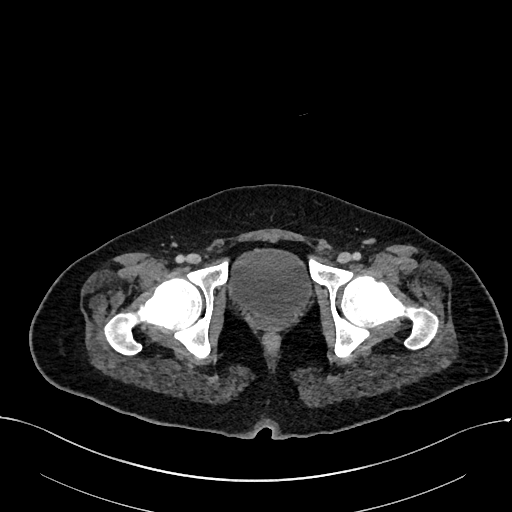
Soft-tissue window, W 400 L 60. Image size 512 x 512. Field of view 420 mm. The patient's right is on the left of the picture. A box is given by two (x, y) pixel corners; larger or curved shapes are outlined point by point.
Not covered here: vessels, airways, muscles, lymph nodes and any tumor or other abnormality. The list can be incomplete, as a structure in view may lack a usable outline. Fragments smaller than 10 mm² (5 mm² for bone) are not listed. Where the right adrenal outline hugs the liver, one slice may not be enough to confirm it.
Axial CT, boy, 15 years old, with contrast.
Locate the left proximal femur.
Outline (358, 276) (370, 276) (380, 280) (406, 306) (412, 308) (420, 306) (432, 312) (438, 319) (438, 326) (431, 342) (415, 350) (405, 347) (404, 341) (412, 332) (413, 321) (404, 315) (369, 328) (350, 322) (342, 311) (341, 303) (344, 288); about 23.8 cm² on this slice.
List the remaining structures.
Right proximal femur: outline (171, 278) (187, 280) (199, 291) (202, 308) (198, 319) (192, 325) (177, 330) (142, 321) (131, 328) (133, 339) (142, 346) (140, 352) (136, 355) (125, 355) (116, 351) (106, 339) (105, 324) (117, 314) (137, 311) (152, 296) (157, 286); about 24.7 cm² on this slice
Urinary bladder: outline (266, 247) (291, 252) (299, 257) (305, 266) (311, 281) (311, 293) (305, 306) (294, 315) (271, 315) (244, 308) (229, 293) (230, 273) (236, 259) (248, 250); about 31.2 cm² on this slice
Prostate: (251, 312)-(292, 330); about 3.6 cm² on this slice
Rectum: (262, 332)-(280, 350); about 2.0 cm² on this slice
Other bones: outline (223, 262) (227, 263) (227, 278) (224, 283) (217, 285) (213, 289) (213, 307) (207, 330) (209, 353) (204, 357) (197, 357) (174, 336) (178, 330) (183, 330) (192, 326) (202, 313) (202, 295) (198, 288) (187, 279) (188, 274); outline (311, 260) (327, 266) (346, 270) (352, 274) (352, 279) (343, 288) (340, 308) (343, 315) (350, 323) (357, 327) (364, 328) (369, 334) (345, 357) (339, 357) (334, 351) (336, 327) (330, 307) (330, 292) (325, 285) (318, 283) (312, 278) (309, 265)
Outer skin contour: outline (258, 184) (288, 184) (334, 196) (404, 222) (462, 258) (479, 277) (501, 319) (509, 344) (501, 368) (482, 381) (418, 407) (336, 433) (286, 439) (267, 431) (242, 439) (151, 423) (69, 393) (53, 385) (38, 370) (30, 351) (30, 326) (42, 299) (71, 264) (113, 238) (191, 202) (230, 188)